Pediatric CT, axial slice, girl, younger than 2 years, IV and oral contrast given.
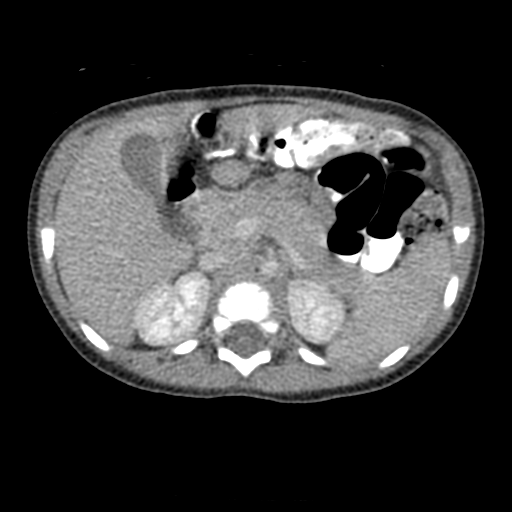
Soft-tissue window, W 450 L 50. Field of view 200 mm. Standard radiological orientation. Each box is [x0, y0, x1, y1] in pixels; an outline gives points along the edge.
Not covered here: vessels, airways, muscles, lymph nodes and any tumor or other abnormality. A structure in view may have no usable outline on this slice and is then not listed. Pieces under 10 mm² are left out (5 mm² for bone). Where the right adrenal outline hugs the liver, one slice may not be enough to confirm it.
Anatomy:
| Organ or tissue | Where |
|---|---|
| Spinal canal | outline 243,323 252,324 256,326 261,331 262,334 261,347 255,353 250,355 240,355 235,353 228,346 227,342 227,335 231,328 |
| Liver | outline 184,113 188,114 187,120 175,160 168,170 164,145 151,129 130,129 117,143 115,159 121,175 144,201 157,209 163,229 192,248 189,262 178,273 155,279 140,291 132,308 132,340 126,345 119,344 89,325 64,289 54,241 58,199 73,165 100,133 125,122; outline 266,104 303,105 322,108 326,111 277,127 251,131 241,136 233,135 228,131 224,119 224,114 227,111 235,108; 30.3 cm² |
| Gallbladder | outline 134,130 146,130 152,133 157,137 161,145 163,181 161,200 158,203 153,203 146,199 132,185 118,162 119,144 128,133; 3.9 cm² |
| Spleen | outline 437,238 448,241 449,270 439,300 420,329 381,357 354,364 331,361 326,348 346,323 352,310 352,299 375,279 393,270 415,248; 12.6 cm² |
| Stomach | [257, 187, 298, 197] |
| Pancreas | outline 248,197 288,201 306,208 315,219 321,245 334,257 368,274 370,279 366,286 357,293 347,295 314,279 309,275 301,254 291,244 270,235 256,217 245,217 235,222 234,242 225,246 206,243 200,234 204,220 218,210; 9.0 cm² |
| Duodenum | outline 207,191 237,192 241,195 241,197 209,213 194,226 186,224 182,218 181,213 183,206 194,197; 1.7 cm² |
| Small intestine | outline 224,158 235,158 245,163 249,167 249,178 246,183 241,187 230,188 219,185 209,175 208,170 211,164; outline 412,145 418,146 425,155 428,183 399,220 401,248 397,257 379,273 334,254 322,239 309,198 297,187 280,185 273,179 275,174 283,171 310,174 332,158 349,152 374,154 388,147; 18.8 cm² |
| Large intestine | outline 183,157 192,158 197,163 198,172 196,180 198,190 190,197 178,203 169,205 164,202 166,182 175,169 178,161; outline 207,109 215,110 219,114 222,124 222,134 219,139 215,141 206,142 199,141 194,137 190,129 190,122 195,114; outline 316,117 356,120 398,130 406,134 411,142 387,145 376,151 344,151 312,169 299,166 285,168 271,160 259,160 241,154 212,160 202,157 210,150 232,146 249,134 282,128; outline 431,187 438,188 445,196 449,209 451,232 446,235 426,239 408,249 400,233 400,224 406,213 422,194; 15.4 cm² |
| Right kidney | outline 188,272 201,272 209,281 209,297 200,326 192,335 178,343 159,346 145,343 139,337 134,324 135,307 140,296 155,282 166,281 173,284; 6.5 cm² |
| Left kidney | outline 300,278 311,280 331,291 339,297 345,307 343,323 327,343 319,344 308,340 295,330 290,321 288,285 292,280; 4.4 cm² |
| Bones | [41, 228, 53, 260]; [81, 324, 109, 350]; [173, 339, 197, 353]; outline 242,282 257,284 267,292 270,303 268,307 269,312 261,321 275,322 277,328 274,332 266,331 258,322 250,319 233,321 220,332 216,331 214,327 214,318 220,314 218,309 219,300 229,287; outline 219,348 228,349 244,359 247,359 258,352 268,350 270,358 268,361 258,364 248,374 244,375 229,361 220,359 218,356; [298, 347, 325, 364]; [380, 346, 408, 367]; [444, 276, 458, 307]; [453, 226, 469, 243] |
| Skin surface | outline 245,83 328,87 404,104 437,123 469,160 479,185 484,218 483,250 475,288 463,318 450,337 429,359 399,381 367,393 306,403 157,393 126,384 93,366 69,343 48,312 31,269 27,214 35,174 55,139 76,119 109,102 161,90 |